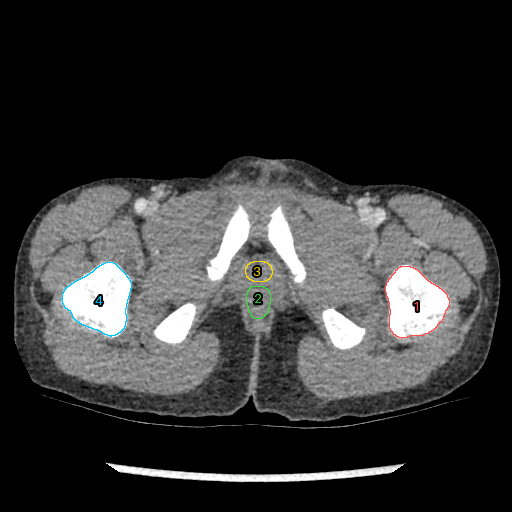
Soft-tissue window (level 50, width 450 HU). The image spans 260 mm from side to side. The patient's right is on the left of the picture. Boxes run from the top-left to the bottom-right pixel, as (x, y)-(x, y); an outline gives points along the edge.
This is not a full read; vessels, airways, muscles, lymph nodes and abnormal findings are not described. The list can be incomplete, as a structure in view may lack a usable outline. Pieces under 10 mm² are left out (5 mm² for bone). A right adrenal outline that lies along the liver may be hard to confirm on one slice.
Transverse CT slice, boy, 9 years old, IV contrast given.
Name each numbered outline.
1: left proximal femur
2: rectum
3: prostate
4: right proximal femur
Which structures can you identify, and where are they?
[{"structure": "right proximal femur", "location": ["outline (105, 262) (115, 263) (131, 282) (125, 309) (125, 326) (120, 332) (111, 336) (76, 321) (70, 311) (64, 307) (61, 299) (67, 286)"]},
{"structure": "prostate", "location": ["outline (253, 261) (264, 261) (271, 266) (272, 274) (269, 279) (265, 281) (253, 281) (246, 276) (245, 268) (247, 264)"]},
{"structure": "rectum", "location": ["outline (251, 286) (263, 286) (269, 290) (269, 308) (267, 313) (261, 318) (252, 317) (248, 310) (246, 303) (246, 294)"]},
{"structure": "left proximal femur", "location": ["outline (400, 266) (417, 269) (429, 281) (441, 288) (449, 299) (449, 305) (442, 321) (433, 330) (423, 335) (401, 338) (393, 334) (389, 328) (390, 310) (385, 285)"]},
{"structure": "other bones", "location": ["outline (187, 303) (193, 304) (195, 306) (195, 313) (192, 323) (185, 337) (180, 342) (177, 343) (169, 343) (159, 339) (154, 333) (155, 329) (170, 314)", "outline (239, 206) (241, 206) (247, 214) (247, 219) (250, 225) (247, 238) (232, 256) (228, 268) (223, 275) (219, 279) (212, 280) (208, 276) (207, 267) (211, 265) (210, 261) (217, 255) (229, 221)", "outline (278, 207) (281, 208) (281, 212) (287, 222) (292, 236) (295, 253) (305, 271) (305, 277) (300, 282) (294, 280) (295, 275) (292, 273) (288, 265) (268, 238) (268, 224) (272, 218) (271, 214)", "outline (332, 308) (360, 328) (364, 329) (365, 332) (361, 340) (357, 344) (344, 349) (336, 347) (333, 344) (327, 332) (322, 317) (322, 314) (325, 310)"]},
{"structure": "outer skin contour", "location": ["outline (241, 157) (297, 160) (352, 184) (416, 186) (442, 194) (474, 214) (493, 242) (500, 285) (491, 343) (476, 373) (453, 392) (429, 403) (380, 415) (323, 422) (295, 421) (251, 408) (211, 418) (132, 413) (86, 403) (39, 384) (26, 367) (14, 332) (16, 260) (24, 234) (37, 213) (60, 194) (90, 182) (108, 178) (200, 176)"]}]